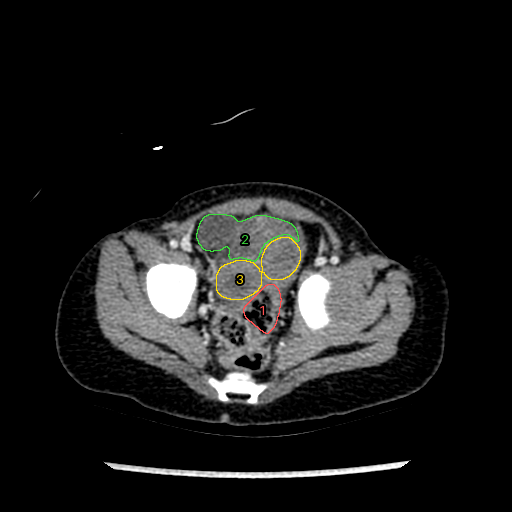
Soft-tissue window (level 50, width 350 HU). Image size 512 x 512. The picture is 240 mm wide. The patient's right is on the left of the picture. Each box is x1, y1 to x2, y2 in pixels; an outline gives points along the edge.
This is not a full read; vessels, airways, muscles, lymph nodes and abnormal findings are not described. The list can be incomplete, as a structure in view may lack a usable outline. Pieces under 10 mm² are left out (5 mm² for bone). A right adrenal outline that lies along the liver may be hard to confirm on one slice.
Axial CT image, male aged 2, with intravenous contrast.
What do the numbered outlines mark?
1: large bowel
2: small bowel
3: bladder
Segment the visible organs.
Small bowel at outline [208, 214, 231, 215, 238, 221, 255, 215, 278, 218, 295, 227, 299, 240, 296, 241, 287, 234, 279, 235, 264, 244, 255, 261, 241, 257, 230, 259, 228, 256, 229, 249, 226, 246, 220, 250, 210, 251, 203, 249, 198, 243, 196, 233, 199, 223]. Large bowel at x1=243 y1=284 x2=281 y2=333. Bladder at outline [280, 237, 291, 238, 300, 250, 299, 263, 289, 276, 283, 279, 270, 279, 262, 272, 261, 285, 258, 290, 243, 299, 226, 298, 217, 292, 216, 274, 221, 266, 235, 260, 246, 260, 253, 262, 261, 271, 261, 257, 264, 249, 271, 241]. Rectum at outline [224, 307, 233, 308, 257, 331, 268, 337, 270, 356, 267, 365, 261, 371, 252, 373, 232, 369, 221, 364, 218, 358, 218, 343, 212, 331, 211, 323, 214, 314]. Bone: x1=146 y1=263 x2=195 y2=318; outline [231, 372, 247, 373, 255, 381, 255, 384, 257, 386, 265, 386, 258, 394, 255, 402, 251, 403, 248, 401, 251, 395, 246, 392, 227, 391, 225, 393, 225, 396, 227, 398, 226, 400, 222, 400, 218, 397, 217, 390, 209, 380, 211, 378, 216, 381, 220, 380, 226, 374]; x1=298 y1=275 x2=328 y2=328. The body surface (skin) is at outline [244, 181, 278, 182, 316, 192, 351, 214, 391, 256, 402, 259, 420, 256, 435, 264, 447, 287, 448, 319, 440, 363, 420, 389, 396, 401, 336, 417, 238, 427, 199, 423, 159, 413, 121, 397, 90, 390, 68, 373, 56, 348, 55, 322, 64, 287, 85, 253, 108, 234, 159, 214, 196, 190].